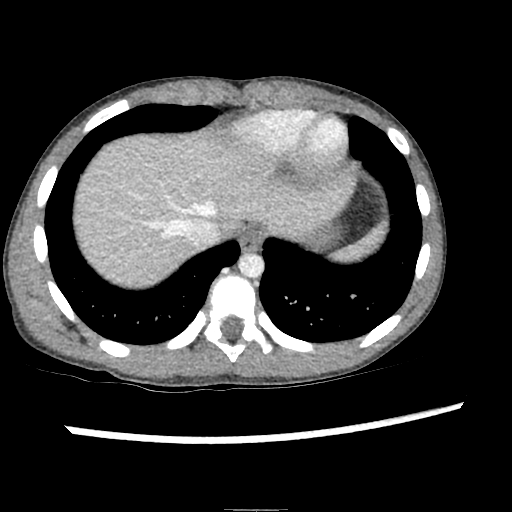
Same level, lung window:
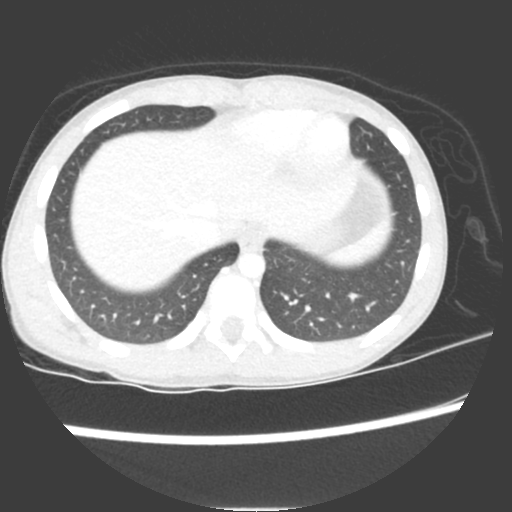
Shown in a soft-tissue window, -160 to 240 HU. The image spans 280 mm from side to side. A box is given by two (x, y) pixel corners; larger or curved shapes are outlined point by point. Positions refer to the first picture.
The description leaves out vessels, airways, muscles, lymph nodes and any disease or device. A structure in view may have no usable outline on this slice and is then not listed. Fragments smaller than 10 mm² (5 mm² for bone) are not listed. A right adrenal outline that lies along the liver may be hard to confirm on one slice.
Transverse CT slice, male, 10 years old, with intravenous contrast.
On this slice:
| Organ or tissue | Where |
|---|---|
| Spinal canal | (221, 317)-(243, 339) |
| Right lung | outline (145, 104) (209, 106) (216, 114) (195, 129) (138, 131) (101, 144) (79, 173) (73, 190) (71, 229) (77, 251) (104, 282) (130, 292) (157, 288) (189, 260) (221, 244) (237, 243) (239, 254) (233, 263) (223, 266) (211, 280) (203, 304) (182, 331) (156, 343) (127, 343) (101, 335) (72, 308) (50, 266) (44, 219) (58, 173) (84, 137) (107, 120) |
| Left lung | outline (356, 116) (378, 128) (405, 159) (421, 217) (421, 244) (409, 290) (388, 317) (356, 337) (307, 341) (277, 327) (262, 304) (260, 281) (266, 268) (263, 246) (269, 238) (274, 238) (338, 266) (361, 264) (382, 249) (392, 229) (393, 214) (385, 187) (351, 153) (348, 123) |
| Heart | outline (272, 109) (307, 110) (339, 119) (347, 132) (347, 150) (340, 167) (323, 179) (297, 183) (273, 176) (256, 164) (236, 145) (231, 127) (244, 116) |
| Esophagus | (240, 228)-(263, 251) |
| Liver | outline (217, 126) (227, 127) (232, 143) (264, 173) (277, 180) (299, 185) (314, 184) (334, 176) (345, 165) (354, 164) (357, 177) (349, 200) (326, 225) (298, 236) (278, 235) (261, 221) (248, 218) (228, 238) (213, 220) (193, 219) (183, 231) (184, 238) (191, 244) (189, 253) (159, 281) (143, 287) (131, 287) (103, 276) (80, 247) (74, 224) (78, 187) (97, 155) (109, 144) (132, 136) (184, 135) |
| Spleen | outline (384, 220) (388, 223) (387, 232) (378, 247) (371, 253) (352, 261) (339, 261) (329, 256) (329, 254) (335, 250) (354, 244) |
| Stomach | outline (334, 220) (337, 222) (339, 226) (341, 236) (339, 241) (329, 249) (316, 251) (304, 241) (293, 239) (318, 232) (328, 226) |
| Large intestine | (359, 170)-(372, 182) |
| Skeleton | (33, 225)-(47, 261); outline (53, 166) (56, 169) (55, 180) (45, 202) (41, 206) (39, 206) (37, 203) (37, 192) (39, 186) (47, 171); outline (48, 282) (52, 282) (65, 298) (73, 313) (73, 319) (67, 317) (53, 300) (49, 292); outline (122, 100) (125, 100) (127, 102) (127, 109) (113, 115) (86, 131) (84, 129) (90, 119) (98, 112); (100, 340)-(129, 357); outline (201, 311) (203, 312) (206, 319) (205, 323) (201, 327) (197, 335) (188, 344) (179, 348) (170, 349) (167, 346) (168, 343) (183, 332); outline (226, 277) (239, 278) (247, 282) (253, 290) (255, 298) (253, 307) (254, 325) (263, 335) (265, 342) (271, 347) (267, 353) (264, 353) (262, 346) (256, 340) (248, 341) (244, 339) (242, 335) (244, 320) (235, 314) (228, 314) (220, 319) (221, 336) (218, 339) (219, 342) (226, 343) (232, 347) (238, 344) (244, 346) (235, 361) (231, 361) (205, 335) (204, 332) (210, 322) (209, 313) (212, 309) (211, 296) (214, 287) (220, 279); outline (262, 312) (281, 332) (288, 336) (310, 344) (312, 348) (309, 351) (301, 352) (291, 350) (280, 345) (260, 325) (258, 316); outline (396, 315) (398, 315) (400, 319) (392, 330) (373, 343) (364, 347) (360, 346) (363, 340) (372, 330) (387, 319); (388, 128)-(409, 154); (416, 185)-(430, 215); (416, 244)-(430, 278) |
| Outer skin contour | outline (179, 76) (230, 79) (290, 76) (326, 82) (373, 101) (392, 115) (415, 141) (431, 171) (441, 203) (445, 226) (445, 266) (439, 292) (427, 315) (379, 359) (344, 377) (307, 385) (275, 388) (230, 385) (158, 387) (127, 383) (69, 365) (37, 350) (20, 335) (1, 284) (1, 245) (38, 160) (59, 132) (96, 101) (137, 83) |